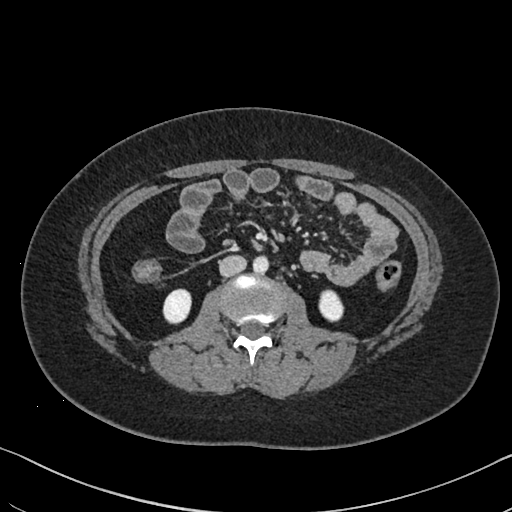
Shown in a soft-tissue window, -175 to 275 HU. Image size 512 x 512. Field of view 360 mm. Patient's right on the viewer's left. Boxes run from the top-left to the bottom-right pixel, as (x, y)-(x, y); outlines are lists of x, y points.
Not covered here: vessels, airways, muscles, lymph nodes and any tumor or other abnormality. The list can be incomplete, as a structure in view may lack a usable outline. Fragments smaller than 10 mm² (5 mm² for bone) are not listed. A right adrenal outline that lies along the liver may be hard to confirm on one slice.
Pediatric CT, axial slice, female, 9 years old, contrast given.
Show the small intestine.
Outline (215, 179) (221, 182) (221, 190) (211, 199) (205, 208) (205, 214) (197, 228) (205, 240) (203, 249) (195, 253) (189, 253) (174, 247) (166, 239) (166, 229) (171, 217) (180, 209) (180, 192) (187, 186); (223, 167)-(279, 203); outline (297, 176) (324, 180) (330, 183) (337, 193) (349, 192) (358, 203) (373, 204) (379, 214) (397, 225) (397, 249) (370, 268) (354, 284) (346, 287) (334, 283) (323, 272) (305, 271) (300, 263) (300, 254) (303, 251) (325, 252) (332, 256) (329, 262) (331, 265) (344, 265) (361, 251) (371, 233) (358, 215) (346, 216) (333, 202) (300, 189) (295, 181).
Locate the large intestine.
At (131, 259)-(166, 287); (143, 247)-(152, 255); (376, 260)-(401, 291).
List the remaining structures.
Spinal canal: (242, 321)-(264, 340)
Right kidney: (163, 288)-(191, 324)
Left kidney: (318, 289)-(344, 323)
Skeleton: outline (240, 335) (250, 340) (256, 340) (262, 336) (267, 336) (270, 338) (272, 344) (269, 347) (260, 347) (255, 353) (253, 363) (250, 363) (247, 348) (243, 345) (239, 345) (237, 347) (234, 347) (233, 345); (236, 276)-(256, 287); (240, 314)-(273, 323)
Outer skin contour: outline (250, 107) (324, 116) (373, 132) (430, 168) (478, 221) (495, 261) (499, 302) (480, 372) (468, 392) (449, 409) (405, 431) (348, 447) (274, 449) (253, 445) (190, 445) (150, 439) (110, 425) (69, 401) (42, 371) (26, 334) (20, 288) (30, 241) (50, 202) (91, 160) (141, 130) (196, 112)